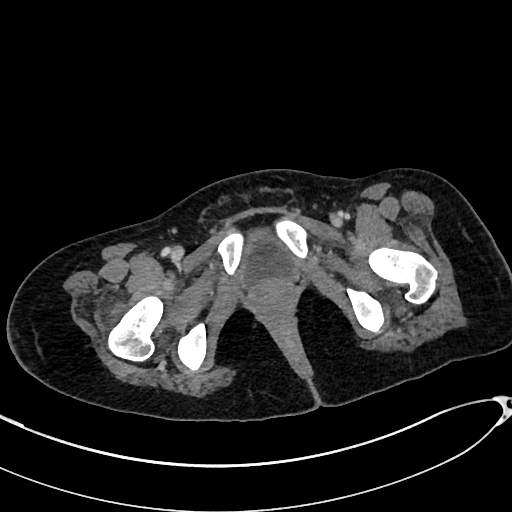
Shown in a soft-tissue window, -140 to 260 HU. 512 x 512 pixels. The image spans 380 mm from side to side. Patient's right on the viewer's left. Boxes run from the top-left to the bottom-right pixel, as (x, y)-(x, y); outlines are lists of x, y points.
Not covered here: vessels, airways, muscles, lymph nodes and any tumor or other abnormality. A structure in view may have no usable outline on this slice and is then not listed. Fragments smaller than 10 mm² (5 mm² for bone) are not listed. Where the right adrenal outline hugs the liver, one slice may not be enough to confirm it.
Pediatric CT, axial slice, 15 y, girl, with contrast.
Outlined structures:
Bladder at outline (264, 228) (270, 230) (295, 257) (298, 262) (299, 272) (292, 281) (276, 287) (247, 291) (242, 288) (238, 279) (246, 236) (253, 230). The rectum is at (266, 311)-(297, 342). Upper right femur: (107, 296)-(163, 360). The upper left femur is at (368, 247)-(437, 303). Remaining bones: (178, 324)-(205, 369); (218, 234)-(242, 273); (276, 220)-(307, 257); (348, 289)-(383, 331). Body surface (skin) at outline (396, 168) (424, 170) (454, 186) (471, 205) (510, 264) (509, 347) (454, 361) (346, 405) (260, 421) (171, 421) (98, 407) (64, 395) (33, 377) (20, 365) (10, 348) (6, 325) (18, 288) (37, 265) (65, 246) (149, 220) (205, 186) (248, 172) (290, 169) (323, 176) (361, 178).